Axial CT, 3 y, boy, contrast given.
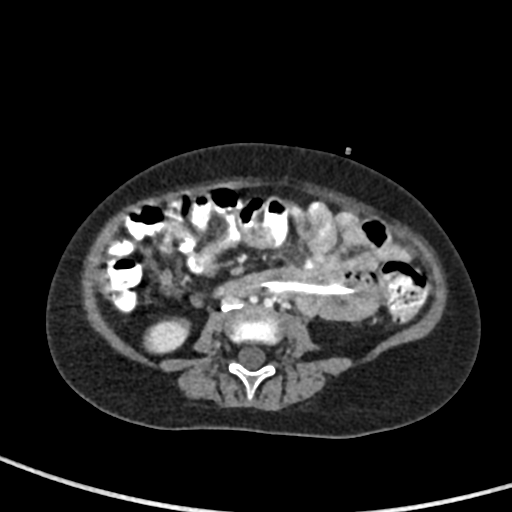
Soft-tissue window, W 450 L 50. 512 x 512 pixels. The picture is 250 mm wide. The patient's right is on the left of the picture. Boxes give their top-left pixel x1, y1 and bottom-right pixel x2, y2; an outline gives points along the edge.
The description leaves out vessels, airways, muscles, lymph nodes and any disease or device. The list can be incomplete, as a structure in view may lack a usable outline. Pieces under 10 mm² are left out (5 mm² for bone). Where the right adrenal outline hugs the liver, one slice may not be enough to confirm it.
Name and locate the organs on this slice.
Large intestine: outline [173, 197, 181, 201, 179, 214, 193, 232, 196, 244, 192, 252, 181, 254, 155, 270, 143, 269, 135, 306, 131, 312, 125, 312, 96, 290, 94, 269, 98, 258, 118, 225, 132, 210]; x1=380 y1=260 x2=430 y2=325. The right kidney is at x1=142 y1=317 x2=190 y2=354. Small intestine: outline [178, 258, 182, 259, 182, 270, 191, 279, 193, 285, 193, 290, 191, 292, 192, 294, 196, 292, 208, 292, 218, 285, 224, 283, 224, 295, 219, 298, 208, 297, 206, 300, 206, 305, 201, 308, 196, 307, 191, 303, 189, 299, 191, 294, 188, 292, 184, 292, 179, 295, 161, 295, 156, 293, 150, 285, 149, 275]; outline [217, 186, 239, 193, 277, 196, 305, 211, 310, 202, 320, 200, 332, 213, 349, 211, 378, 218, 386, 224, 394, 243, 411, 250, 412, 258, 410, 261, 390, 258, 380, 264, 378, 281, 383, 305, 371, 317, 351, 322, 306, 317, 288, 295, 283, 271, 285, 266, 298, 266, 310, 253, 298, 236, 289, 214, 287, 239, 280, 248, 263, 250, 239, 245, 227, 249, 219, 256, 220, 272, 216, 278, 189, 271, 186, 258, 199, 241, 181, 212, 182, 193, 200, 192] with a hole [355, 243, 372, 247, 348, 258, 348, 250]. Duodenum at x1=225 y1=270 x2=286 y2=296. Bones: outline [231, 363, 239, 364, 249, 372, 256, 372, 268, 365, 272, 366, 275, 371, 271, 375, 267, 375, 264, 377, 258, 383, 253, 390, 251, 397, 249, 398, 248, 391, 244, 382, 237, 374, 229, 370, 229, 365]; x1=233 y1=320 x2=275 y2=341. Skin surface: outline [237, 142, 293, 144, 349, 155, 400, 184, 438, 221, 469, 273, 480, 316, 479, 346, 473, 365, 458, 390, 442, 406, 407, 425, 352, 438, 227, 429, 169, 430, 145, 427, 109, 415, 82, 398, 64, 380, 48, 345, 46, 302, 58, 261, 76, 229, 105, 197, 146, 168, 184, 152].